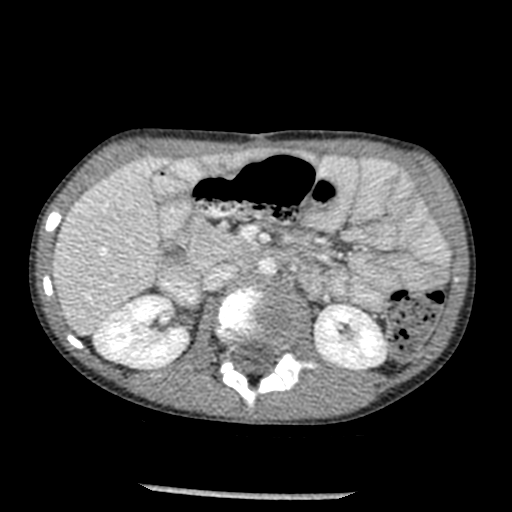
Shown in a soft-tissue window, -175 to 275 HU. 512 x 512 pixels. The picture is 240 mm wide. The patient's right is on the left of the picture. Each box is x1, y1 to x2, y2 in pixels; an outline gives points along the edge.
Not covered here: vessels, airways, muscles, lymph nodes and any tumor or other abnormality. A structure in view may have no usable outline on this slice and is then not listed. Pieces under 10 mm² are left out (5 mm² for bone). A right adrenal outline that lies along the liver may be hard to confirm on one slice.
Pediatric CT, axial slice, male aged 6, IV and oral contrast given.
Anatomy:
| Structure | Location |
|---|---|
| Liver | outline [149, 155, 171, 157, 148, 178, 158, 226, 153, 282, 110, 309, 89, 334, 78, 335, 69, 327, 62, 313, 52, 278, 61, 225, 77, 199, 99, 179, 132, 160]; about 29.1 cm² on this slice |
| Right kidney | outline [143, 294, 159, 294, 169, 299, 174, 306, 173, 311, 162, 313, 153, 321, 152, 326, 156, 330, 178, 326, 189, 332, 189, 342, 181, 354, 170, 363, 152, 369, 135, 368, 109, 360, 92, 343, 94, 329, 105, 316]; about 11.1 cm² on this slice |
| Small intestine | outline [274, 146, 380, 158, 402, 166, 414, 180, 452, 252, 448, 280, 443, 284, 423, 287, 397, 285, 389, 291, 380, 310, 367, 309, 325, 294, 315, 303, 308, 301, 298, 279, 298, 270, 313, 271, 316, 262, 334, 268, 349, 255, 353, 243, 339, 240, 335, 233, 320, 233, 300, 224, 307, 207, 336, 206, 342, 199, 342, 188, 332, 177, 320, 175, 310, 157, 289, 150, 273, 151, 245, 160, 230, 173, 212, 172, 194, 178, 188, 186, 189, 209, 193, 213, 189, 220, 188, 242, 173, 237, 160, 238, 160, 212, 150, 185, 150, 177, 156, 170, 179, 158]; about 43.7 cm² on this slice |
| Duodenum | x1=157 y1=240 x2=202 y2=310; outline [262, 246, 282, 248, 304, 254, 311, 259, 311, 267, 298, 267, 291, 259, 285, 255, 264, 255, 261, 252]; about 6.3 cm² on this slice |
| Pancreas | outline [199, 217, 205, 218, 224, 234, 232, 236, 240, 235, 244, 237, 259, 251, 242, 258, 220, 260, 202, 271, 198, 267, 191, 250, 191, 223]; about 4.5 cm² on this slice |
| Large intestine | outline [277, 153, 294, 154, 309, 160, 317, 177, 335, 183, 339, 191, 337, 200, 326, 206, 307, 203, 292, 226, 274, 225, 253, 217, 208, 215, 192, 208, 191, 188, 200, 178, 231, 177, 244, 164]; outline [437, 287, 445, 287, 448, 294, 441, 317, 420, 354, 408, 364, 399, 364, 392, 357, 387, 339, 384, 313, 388, 298, 391, 292, 398, 288, 415, 291]; about 23.4 cm² on this slice |
| Spinal canal | x1=233 y1=337 x2=277 y2=371 |
| Left kidney | outline [338, 302, 358, 308, 375, 322, 387, 343, 387, 356, 382, 363, 366, 368, 348, 368, 327, 361, 318, 353, 313, 337, 316, 320, 325, 307]; about 8.4 cm² on this slice |
| Skeleton | x1=43 y1=276 x2=52 y2=295; x1=45 y1=211 x2=61 y2=231; x1=67 y1=335 x2=82 y2=348; x1=217 y1=287 x2=261 y2=338; outline [225, 362, 230, 362, 233, 366, 233, 369, 240, 373, 246, 379, 247, 387, 253, 392, 255, 392, 253, 403, 251, 405, 234, 388, 227, 385, 223, 381, 223, 374, 220, 370]; outline [286, 354, 290, 354, 297, 362, 307, 364, 311, 363, 313, 367, 301, 367, 297, 374, 297, 381, 289, 389, 273, 390, 264, 393, 259, 392, 258, 389, 261, 381, 274, 371, 279, 361] |
| Outer skin contour | outline [136, 128, 233, 132, 349, 130, 405, 140, 430, 152, 444, 167, 461, 197, 475, 251, 471, 310, 461, 339, 450, 357, 425, 382, 389, 405, 349, 421, 315, 426, 242, 425, 171, 415, 128, 401, 89, 380, 58, 351, 36, 315, 29, 287, 30, 245, 44, 204, 67, 173, 104, 140] |